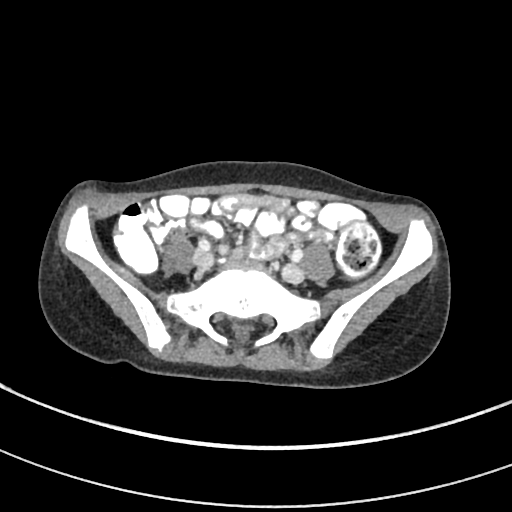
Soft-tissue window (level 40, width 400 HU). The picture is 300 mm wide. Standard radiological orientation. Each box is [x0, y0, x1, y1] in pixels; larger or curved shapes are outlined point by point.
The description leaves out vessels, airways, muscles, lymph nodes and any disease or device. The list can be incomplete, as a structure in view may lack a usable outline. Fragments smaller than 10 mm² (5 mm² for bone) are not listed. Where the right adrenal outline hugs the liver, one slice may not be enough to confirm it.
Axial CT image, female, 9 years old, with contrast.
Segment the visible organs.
| Structure | Location |
|---|---|
| Small bowel | outline 228,193 287,197 293,206 301,199 318,200 323,206 329,202 343,202 361,209 367,217 347,221 338,231 332,249 319,240 301,241 273,260 242,257 219,264 216,262 218,244 228,242 238,246 246,241 249,230 240,222 229,224 221,239 198,234 166,241 156,247 147,225 158,227 164,222 158,202 161,195 181,194 214,200 |
| Large bowel | outline 148,198 155,198 162,217 162,221 158,225 151,222 146,224 157,252 159,267 151,274 142,275 130,269 122,261 113,244 111,234 118,214 127,204; [335, 220, 382, 279] |
| Bone | outline 83,206 87,208 89,229 101,258 114,273 135,288 151,303 163,324 170,338 162,346 161,350 148,344 144,326 126,293 105,272 66,247 65,241 70,221 76,210; outline 229,269 245,272 251,269 265,273 291,294 317,302 319,315 299,327 283,331 272,341 256,345 258,340 272,333 277,326 273,316 260,313 238,317 217,311 210,315 208,322 216,333 226,339 224,344 168,310 170,296 191,292; outline 413,220 423,221 431,237 431,254 420,264 374,292 349,319 334,344 331,356 327,358 316,357 310,348 334,312 340,306 376,284 391,269 403,249 410,223 |
| Body surface (skin) | outline 223,160 302,164 368,188 409,196 426,205 443,234 451,286 445,328 430,355 411,371 389,381 329,390 154,375 127,365 94,361 64,343 42,311 38,273 46,235 67,193 89,180 124,182 193,164 |